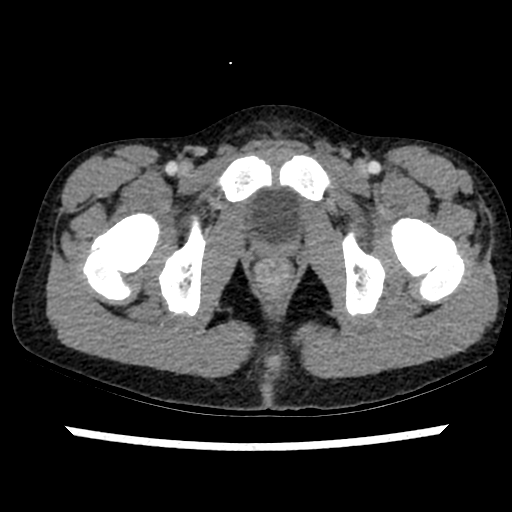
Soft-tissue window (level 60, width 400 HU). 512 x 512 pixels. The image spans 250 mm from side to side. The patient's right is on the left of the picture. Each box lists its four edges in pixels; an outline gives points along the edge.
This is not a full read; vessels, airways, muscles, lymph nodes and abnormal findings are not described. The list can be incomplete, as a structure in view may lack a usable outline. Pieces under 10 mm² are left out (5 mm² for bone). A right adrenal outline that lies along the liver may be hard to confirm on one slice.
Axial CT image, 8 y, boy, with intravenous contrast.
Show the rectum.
At left=254, top=256, right=294, bottom=304.
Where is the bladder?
Outline (270, 185) (284, 185) (293, 189) (298, 194) (303, 207) (303, 222) (297, 245) (292, 250) (280, 254) (265, 254) (255, 249) (250, 242) (247, 229) (248, 207) (253, 195) (259, 189).
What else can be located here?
- Upper right femur: outline (135, 212) (150, 214) (156, 220) (159, 237) (149, 260) (134, 273) (122, 277) (130, 290) (127, 297) (120, 301) (112, 301) (91, 287) (84, 273) (84, 263) (92, 242) (117, 221)
- Upper left femur: outline (403, 217) (422, 220) (453, 239) (464, 262) (464, 274) (459, 285) (446, 297) (437, 301) (423, 298) (419, 292) (419, 285) (424, 276) (412, 276) (398, 260) (392, 245) (390, 228)
- Remaining bones: outline (195, 221) (205, 245) (200, 272) (200, 302) (197, 311) (190, 315) (186, 312) (176, 313) (169, 309) (161, 293) (159, 276) (166, 260) (187, 242); left=219, top=155, right=271, bottom=201; left=279, top=155, right=329, bottom=200; left=342, top=233, right=384, bottom=315
- Body surface (skin): outline (262, 105) (304, 108) (363, 134) (442, 144) (468, 156) (481, 167) (510, 213) (511, 239) (510, 301) (488, 354) (474, 365) (440, 381) (376, 403) (331, 410) (228, 411) (143, 397) (58, 367) (27, 350) (19, 341) (12, 323) (14, 290) (38, 210) (59, 170) (77, 154) (99, 144) (189, 134) (239, 110)